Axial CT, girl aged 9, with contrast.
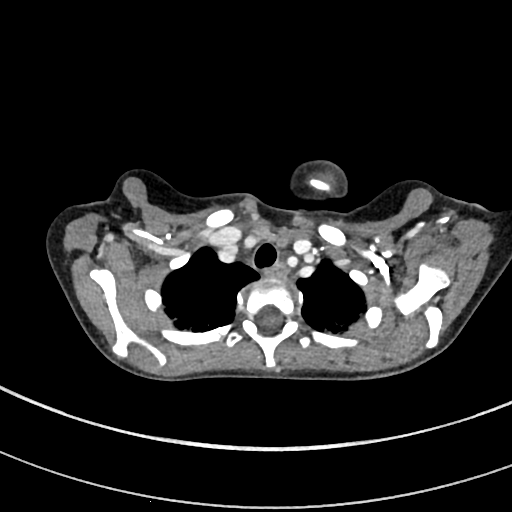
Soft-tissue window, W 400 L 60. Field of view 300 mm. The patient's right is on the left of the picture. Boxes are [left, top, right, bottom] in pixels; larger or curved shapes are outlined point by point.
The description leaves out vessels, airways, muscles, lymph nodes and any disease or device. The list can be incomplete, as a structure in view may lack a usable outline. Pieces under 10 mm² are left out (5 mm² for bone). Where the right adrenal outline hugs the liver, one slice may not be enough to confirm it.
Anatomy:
Right lung at outline 201,248 209,248 225,264 239,262 249,267 258,277 237,292 233,318 228,323 204,331 194,331 190,327 180,328 176,324 177,318 167,313 162,288 166,278 186,265. The spinal canal is at [255, 305, 283, 334]. Esophagus at [263, 262, 289, 277]. Left lung: outline 323,260 328,260 345,273 361,290 364,297 364,310 345,329 336,332 327,329 318,330 311,326 302,315 304,296 297,282 301,278 308,278. Bones: outline 93,270 107,270 111,273 115,282 115,302 121,318 127,327 140,340 155,348 164,356 164,363 161,364 146,345 137,341 131,341 127,344 127,353 125,355 119,355 114,351 113,347 117,340 116,329 108,308 104,292 101,286 90,276 90,273; [145, 290, 160, 310]; outline 223,326 228,327 228,332 226,334 215,341 201,344 183,345 169,340 163,334 165,330 203,333; [170, 254, 188, 268]; [207, 210, 232, 227]; [227, 334, 239, 345]; [238, 296, 242, 304]; outline 245,320 250,320 255,325 256,332 260,336 265,338 272,338 277,336 289,321 293,321 297,324 297,327 294,332 284,338 275,347 273,352 273,365 267,365 266,358 261,346 244,329 243,322; [246, 288, 293, 314]; [301, 338, 309, 346]; [311, 180, 327, 189]; [314, 332, 355, 347]; [319, 225, 345, 245]; [350, 270, 367, 285]; outline 371,247 373,247 374,253 377,256 381,256 385,251 390,252 390,255 384,259 389,271 388,281 386,281 378,268 364,254; [366, 307, 381, 327]; outline 422,265 442,271 446,275 448,283 444,287 436,291 429,299 416,309 407,314 404,314 399,309 395,301 399,296 407,293 418,282 420,267; [425, 307, 441, 347]. Skin surface: outline 313,160 330,162 344,174 346,188 338,203 342,207 363,204 398,182 418,180 454,198 491,209 510,209 510,266 447,347 403,373 352,381 250,377 163,381 131,373 100,352 76,318 48,258 48,230 61,212 102,198 124,174 132,170 152,172 177,189 195,196 244,193 274,206 290,206 296,201 292,188 294,173.